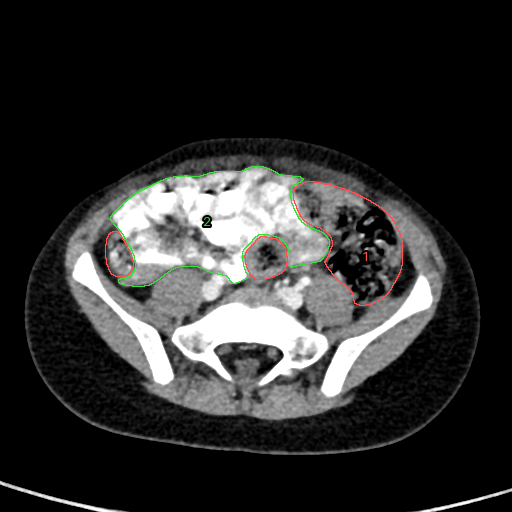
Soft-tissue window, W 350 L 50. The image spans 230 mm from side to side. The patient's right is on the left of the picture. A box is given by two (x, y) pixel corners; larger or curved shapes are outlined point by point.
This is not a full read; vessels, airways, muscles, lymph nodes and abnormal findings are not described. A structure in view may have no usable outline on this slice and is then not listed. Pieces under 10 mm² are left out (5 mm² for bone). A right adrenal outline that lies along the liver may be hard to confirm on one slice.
Pediatric CT, axial slice, female aged 5, with contrast.
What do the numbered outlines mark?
1: large bowel
2: small bowel
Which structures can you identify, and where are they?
Small bowel at outline (251, 166) (263, 166) (279, 174) (303, 178) (291, 188) (291, 202) (302, 222) (323, 232) (329, 239) (327, 251) (320, 261) (290, 267) (284, 242) (272, 235) (259, 234) (242, 252) (247, 277) (239, 282) (232, 283) (225, 275) (197, 266) (176, 267) (149, 285) (132, 286) (118, 282) (118, 279) (129, 276) (135, 267) (130, 247) (110, 219) (123, 202) (165, 178) (241, 171). Large bowel: (105, 231)-(133, 276); (244, 236)-(287, 279); outline (305, 181) (330, 184) (354, 192) (381, 207) (394, 221) (402, 241) (402, 265) (391, 289) (381, 299) (366, 305) (354, 303) (352, 293) (326, 266) (324, 261) (332, 245) (331, 238) (324, 230) (304, 221) (293, 200) (294, 188). Bone: outline (85, 252) (89, 254) (99, 281) (107, 294) (126, 313) (151, 326) (157, 332) (173, 375) (167, 383) (162, 384) (154, 379) (146, 354) (130, 326) (97, 293) (73, 277) (74, 266) (80, 256); outline (234, 302) (249, 308) (277, 308) (307, 330) (322, 335) (327, 347) (312, 363) (301, 368) (292, 367) (288, 373) (280, 373) (260, 384) (283, 358) (283, 351) (275, 345) (256, 341) (219, 343) (213, 352) (230, 377) (226, 379) (204, 361) (187, 356) (172, 337) (179, 327) (193, 324) (212, 311); outline (420, 276) (426, 279) (430, 289) (432, 300) (429, 306) (399, 320) (373, 338) (353, 361) (345, 375) (339, 392) (332, 396) (326, 395) (322, 391) (322, 385) (339, 346) (349, 338) (370, 332) (394, 315) (408, 298). The body surface (skin) is at outline (226, 135) (298, 138) (356, 156) (385, 173) (433, 210) (458, 241) (477, 287) (479, 337) (470, 368) (458, 391) (445, 408) (417, 432) (384, 447) (338, 455) (282, 457) (197, 449) (135, 439) (100, 429) (68, 410) (41, 379) (26, 340) (24, 300) (32, 266) (63, 217) (90, 193) (152, 158) (193, 140).